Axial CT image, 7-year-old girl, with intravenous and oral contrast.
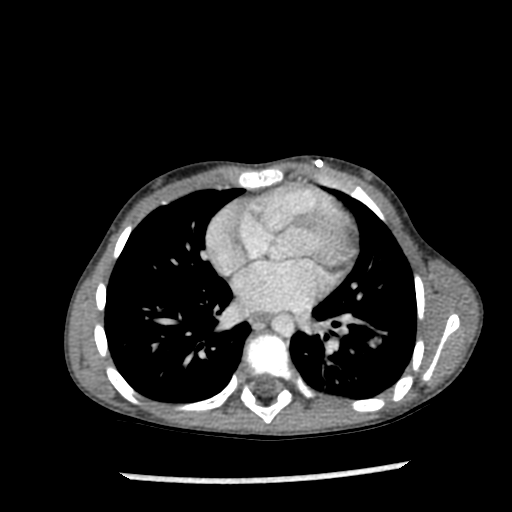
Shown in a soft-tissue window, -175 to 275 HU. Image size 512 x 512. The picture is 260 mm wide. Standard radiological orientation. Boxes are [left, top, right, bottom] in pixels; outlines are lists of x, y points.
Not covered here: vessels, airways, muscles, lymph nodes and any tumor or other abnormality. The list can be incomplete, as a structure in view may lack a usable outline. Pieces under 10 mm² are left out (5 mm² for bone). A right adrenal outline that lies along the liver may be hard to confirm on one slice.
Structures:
- Right lung: outline 205,188 243,190 211,219 205,235 204,254 233,293 231,303 219,318 220,324 229,327 246,321 251,331 237,369 218,393 199,401 163,403 138,393 112,361 103,319 106,288 112,267 136,225 156,207
- Nipple region of the right breast: [151, 180, 162, 189]
- Heart: outline 286,185 313,186 341,202 353,220 357,247 353,262 342,280 310,309 265,311 242,300 217,270 208,253 207,235 214,217 234,200
- Spinal canal: [253, 375, 278, 397]
- Esophagus: [254, 311, 269, 322]
- Left lung: [290, 335, 323, 385]; outline 347,197 370,210 390,232 407,261 415,294 415,335 409,359 392,383 369,394 354,388 359,379 355,374 353,380 347,379 348,385 344,387 337,377 328,384 324,372 330,366 342,370 330,358 340,350 351,325 372,332 364,343 374,351 382,345 385,337 390,336 390,331 376,327 351,311 321,319 314,314 314,309 344,283 360,255 360,229 345,199 with a hole 355,279 360,280 360,285 352,291 347,285 with a hole 360,289 364,296 357,302 353,294 with a hole 349,346 370,356 359,353 352,356 346,349
- Nipple region of the left breast: [361, 170, 373, 181]
- Skeleton: [94, 325, 106, 356]; [95, 283, 105, 309]; outline 108,368 114,369 132,389 132,396 136,400 136,402 130,401 117,390 108,378; [114, 226, 131, 257]; outline 233,376 235,376 237,380 236,386 220,405 205,410 181,409 183,406 188,404 201,402 219,394 230,383; [239, 169, 281, 187]; outline 246,386 254,397 255,404 261,407 266,408 274,404 278,400 278,395 284,390 287,390 290,393 290,400 267,423 249,408 242,400 242,392; [247, 334, 290, 378]; [297, 379, 311, 396]; outline 356,187 359,187 378,207 383,216 382,219 365,203 352,196 351,193; [353, 399, 383, 411]; [393, 376, 412, 400]; [413, 341, 423, 369]; [415, 276, 424, 318]; outline 452,314 455,314 458,317 459,325 446,338 442,345 431,375 429,379 425,380 423,378 423,375 427,371 434,359 434,356 444,334 447,320
- Outer skin contour: outline 301,155 345,160 376,175 396,195 419,234 470,280 481,301 482,322 473,351 456,378 437,395 396,421 361,431 298,439 261,435 219,437 170,430 116,413 89,398 73,380 66,363 66,315 78,280 128,200 155,178 189,164 206,161 254,163